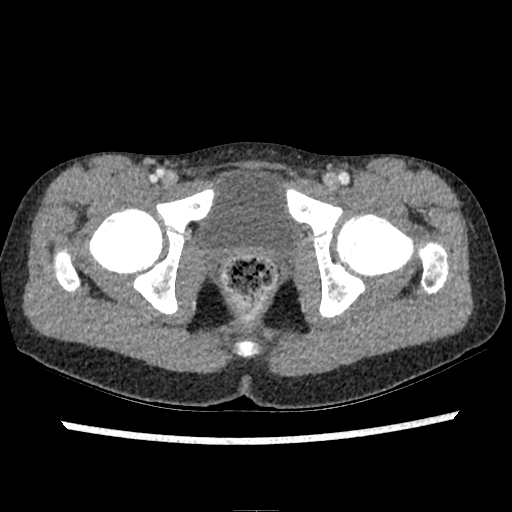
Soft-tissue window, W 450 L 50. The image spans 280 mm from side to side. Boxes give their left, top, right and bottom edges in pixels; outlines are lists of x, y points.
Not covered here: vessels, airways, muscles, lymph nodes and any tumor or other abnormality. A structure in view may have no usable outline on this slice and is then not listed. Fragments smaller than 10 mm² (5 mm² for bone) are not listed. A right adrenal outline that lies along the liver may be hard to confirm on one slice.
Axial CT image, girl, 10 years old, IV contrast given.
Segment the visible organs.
Right proximal femur: outline (58, 249) (65, 250) (69, 254) (71, 264) (79, 281) (79, 286) (73, 291) (65, 289) (59, 283) (56, 277) (53, 266) (53, 257) (54, 252); outline (127, 208) (140, 210) (149, 215) (157, 224) (162, 237) (159, 253) (153, 263) (132, 273) (117, 272) (104, 267) (89, 250) (91, 237) (105, 219); 13.2 cm²
Urinary bladder: outline (234, 169) (271, 172) (283, 178) (287, 210) (300, 235) (297, 254) (291, 264) (281, 263) (265, 247) (208, 248) (198, 241) (200, 227) (214, 202) (216, 180) (223, 172); 20.0 cm²
Rectum: outline (246, 253) (265, 255) (276, 264) (278, 269) (276, 287) (260, 313) (250, 323) (242, 321) (237, 314) (219, 276) (220, 268) (228, 258); 8.9 cm²
Left proximal femur: outline (363, 213) (380, 216) (415, 244) (435, 243) (442, 246) (448, 260) (448, 273) (442, 286) (432, 294) (422, 288) (420, 284) (423, 264) (416, 255) (400, 267) (381, 274) (367, 274) (349, 268) (339, 256) (338, 235) (345, 223); 14.5 cm²
Other bones: outline (206, 189) (213, 192) (212, 202) (205, 216) (198, 220) (190, 220) (184, 228) (182, 234) (184, 241) (174, 283) (177, 309) (171, 314) (166, 314) (156, 309) (133, 286) (134, 280) (139, 275) (148, 272) (163, 261) (168, 253) (169, 240) (166, 232) (168, 227) (156, 206) (180, 200); left=238, top=341, right=255, bottom=355; outline (289, 189) (338, 207) (342, 211) (331, 231) (330, 259) (333, 264) (338, 263) (348, 273) (359, 278) (364, 285) (364, 290) (341, 313) (332, 317) (323, 316) (319, 311) (322, 288) (315, 255) (313, 239) (315, 236) (309, 224) (299, 222) (289, 212) (287, 204)
Skin surface: outline (235, 142) (281, 144) (338, 156) (398, 154) (427, 160) (452, 172) (468, 187) (481, 207) (500, 261) (505, 306) (496, 330) (475, 349) (385, 394) (344, 406) (310, 411) (281, 411) (243, 400) (206, 407) (131, 401) (64, 377) (35, 361) (19, 347) (1, 298) (1, 241) (23, 197) (43, 174) (68, 160) (98, 152) (180, 154)